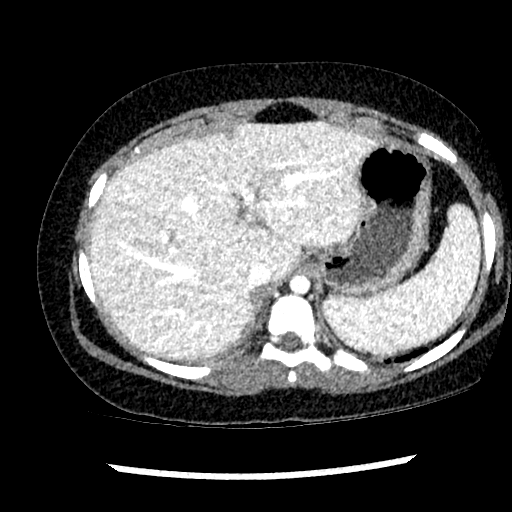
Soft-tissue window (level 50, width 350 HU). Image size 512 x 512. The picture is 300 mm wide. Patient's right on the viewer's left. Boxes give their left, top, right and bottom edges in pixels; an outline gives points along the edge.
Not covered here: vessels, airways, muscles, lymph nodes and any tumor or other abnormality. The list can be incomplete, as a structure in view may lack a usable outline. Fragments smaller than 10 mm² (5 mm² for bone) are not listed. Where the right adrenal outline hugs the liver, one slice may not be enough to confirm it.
Axial CT image, 6 y, girl, IV contrast given.
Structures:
Spinal canal at left=277, top=332, right=308, bottom=354. Liver at outline (315, 120) (350, 128) (380, 142) (363, 155) (355, 170) (359, 208) (349, 232) (335, 243) (305, 247) (285, 276) (257, 288) (251, 296) (252, 310) (247, 332) (228, 349) (200, 359) (173, 360) (152, 355) (126, 339) (100, 301) (91, 263) (94, 217) (109, 182) (123, 168) (152, 152) (233, 126). The spleen is at outline (455, 202) (466, 204) (472, 210) (480, 236) (475, 285) (457, 319) (427, 343) (392, 355) (366, 353) (341, 341) (324, 319) (321, 303) (332, 297) (375, 294) (420, 272) (434, 256) (446, 227) (448, 209). The stomach is at outline (390, 144) (417, 150) (431, 166) (427, 245) (414, 269) (397, 283) (362, 295) (343, 294) (323, 280) (313, 249) (334, 246) (352, 231) (361, 206) (356, 182) (358, 167) (366, 154). Bones: outline (81, 255) (85, 256) (89, 264) (94, 292) (93, 299) (91, 299) (87, 294) (80, 278) (79, 262); left=90, top=175, right=105, bottom=204; outline (148, 358) (153, 358) (156, 360) (179, 366) (206, 367) (209, 371) (207, 374) (198, 378) (179, 377) (162, 371) (151, 365) (147, 360); outline (285, 296) (298, 296) (309, 305) (314, 328) (313, 346) (331, 362) (327, 369) (322, 370) (310, 361) (303, 361) (290, 366) (279, 360) (268, 359) (262, 356) (262, 351) (267, 344) (288, 353) (298, 352) (309, 345) (293, 331) (280, 333) (274, 338) (269, 329) (272, 308) (279, 299); left=289, top=372, right=295, bottom=381; outline (340, 350) (352, 355) (363, 362) (366, 368) (362, 371) (357, 371) (335, 363) (334, 357); outline (458, 332) (461, 332) (461, 337) (456, 344) (443, 355) (420, 367) (409, 370) (408, 369) (408, 367) (415, 361); outline (422, 134) (427, 134) (442, 143) (453, 154) (455, 160) (450, 161) (422, 145) (419, 141) (420, 136); left=483, top=215, right=495, bottom=266. Skin surface: outline (302, 61) (355, 63) (411, 78) (454, 104) (481, 136) (510, 213) (511, 282) (510, 299) (480, 376) (466, 390) (431, 403) (327, 423) (199, 427) (139, 416) (112, 406) (93, 392) (61, 355) (48, 328) (38, 289) (36, 253) (40, 226) (52, 189) (68, 157) (105, 110) (152, 80) (183, 70) (219, 64).